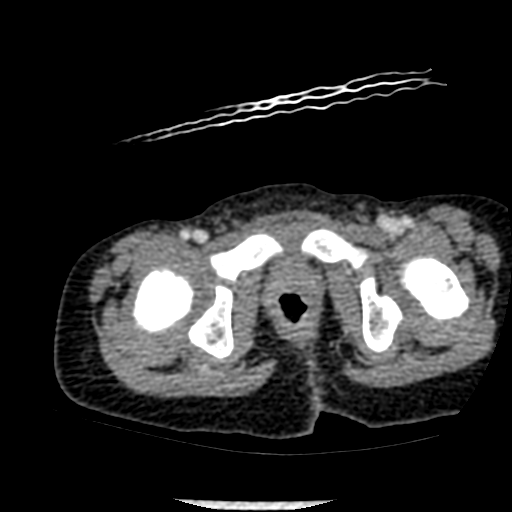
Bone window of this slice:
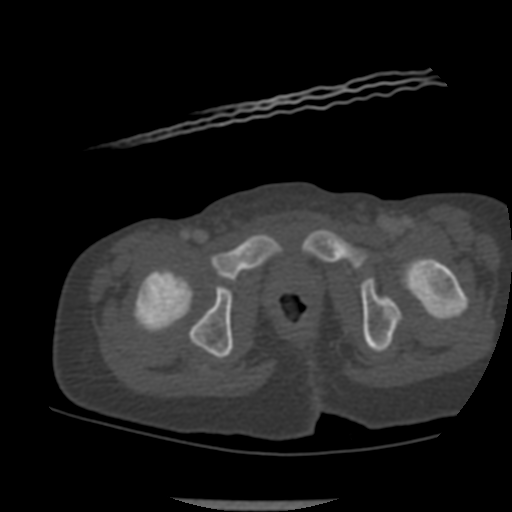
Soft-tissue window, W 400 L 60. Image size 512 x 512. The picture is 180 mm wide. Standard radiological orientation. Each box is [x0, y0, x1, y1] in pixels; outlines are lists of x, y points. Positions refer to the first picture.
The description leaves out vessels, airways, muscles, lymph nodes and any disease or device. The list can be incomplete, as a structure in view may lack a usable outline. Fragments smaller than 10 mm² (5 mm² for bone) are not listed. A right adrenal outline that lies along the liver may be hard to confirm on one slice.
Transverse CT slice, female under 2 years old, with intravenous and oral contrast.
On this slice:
- Rectum: [273, 288, 309, 327]
- Right femoral head: outline 153,272 168,272 179,276 191,288 193,297 188,310 182,316 165,327 155,331 148,331 133,314 133,310 142,281
- Left proximal femur: outline 425,258 433,259 446,266 456,276 468,301 466,308 459,314 446,318 438,318 431,315 405,286 404,275 409,265
- Other bones: outline 218,285 227,288 232,295 230,326 234,346 230,353 222,358 216,357 193,343 188,335 190,327 213,305 216,297 215,288; outline 257,234 265,234 273,238 278,243 281,250 269,256 258,266 240,271 234,280 218,275 210,258 213,255 233,249 250,236; outline 321,229 333,232 353,248 362,251 366,256 361,265 356,268 347,258 342,258 334,262 324,261 315,254 304,251 301,246 305,238 311,232; [360, 277, 402, 351]
- Skin surface: outline 277,183 302,183 384,198 471,194 493,200 510,210 511,271 507,300 510,308 487,362 464,401 441,417 418,423 376,427 332,418 300,436 278,440 161,429 103,415 71,399 56,374 53,342 60,297 78,259 103,238 128,226 187,216 233,194